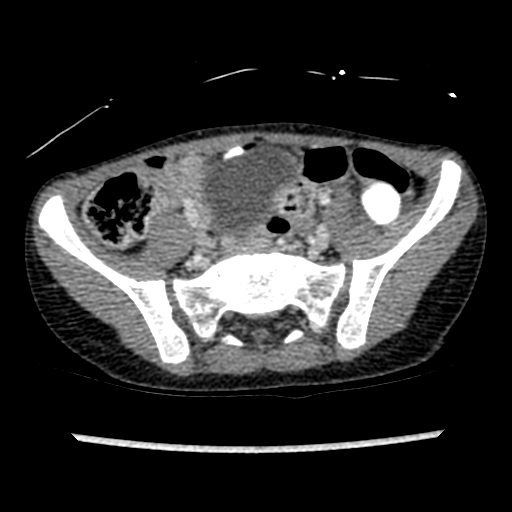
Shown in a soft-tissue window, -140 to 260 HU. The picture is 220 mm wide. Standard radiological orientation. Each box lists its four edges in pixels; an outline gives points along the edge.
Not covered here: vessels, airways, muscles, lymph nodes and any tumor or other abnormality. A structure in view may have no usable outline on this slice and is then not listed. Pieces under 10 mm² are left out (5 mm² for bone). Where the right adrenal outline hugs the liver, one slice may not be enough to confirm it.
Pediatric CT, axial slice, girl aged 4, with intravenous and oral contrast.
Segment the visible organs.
Small intestine: outline (154, 152) (163, 152) (170, 154) (174, 161) (173, 166) (161, 173) (153, 173) (144, 168) (140, 158) (145, 154); left=226, top=140, right=256, bottom=155; outline (373, 181) (387, 182) (394, 187) (399, 194) (399, 213) (397, 217) (389, 223) (372, 223) (359, 202) (358, 197) (361, 189) (367, 183)
Large intestine: outline (125, 168) (136, 168) (150, 174) (162, 185) (169, 198) (169, 203) (153, 214) (145, 243) (136, 253) (131, 254) (115, 253) (98, 241) (86, 226) (82, 211) (83, 202) (91, 189) (106, 176); outline (323, 141) (354, 142) (388, 153) (411, 172) (415, 193) (406, 195) (387, 181) (349, 171) (320, 186) (316, 197) (316, 218) (310, 226) (288, 238) (272, 237) (264, 229) (264, 221) (276, 204) (278, 192) (296, 173) (296, 151) (304, 145)
Urinary bladder: outline (259, 148) (272, 148) (282, 152) (291, 162) (293, 172) (274, 193) (271, 206) (264, 216) (237, 226) (223, 223) (204, 196) (208, 170) (230, 156)
Bones: outline (58, 195) (76, 235) (96, 258) (114, 271) (136, 281) (163, 280) (171, 307) (171, 318) (187, 341) (188, 353) (185, 359) (177, 363) (163, 361) (154, 337) (133, 300) (104, 275) (56, 243) (40, 226) (39, 215) (42, 208) (50, 198); outline (272, 252) (298, 256) (305, 262) (321, 266) (343, 264) (343, 282) (331, 302) (325, 323) (314, 327) (305, 310) (288, 303) (280, 309) (263, 313) (228, 309) (221, 314) (209, 337) (199, 335) (180, 306) (173, 281) (192, 281) (214, 264) (238, 254); left=223, top=335, right=241, bottom=345; left=285, top=330, right=302, bottom=342; outline (444, 160) (454, 162) (461, 170) (450, 208) (386, 272) (372, 304) (365, 341) (357, 347) (344, 347) (338, 341) (337, 328) (350, 299) (353, 260) (371, 259) (386, 253) (416, 225) (431, 203)
Skin surface: outline (270, 122) (308, 123) (380, 140) (435, 144) (455, 151) (469, 164) (479, 182) (486, 206) (485, 250) (471, 295) (436, 354) (406, 371) (345, 384) (228, 392) (168, 392) (114, 379) (71, 352) (42, 318) (26, 274) (24, 228) (30, 205) (41, 187) (61, 173) (112, 159) (184, 132)